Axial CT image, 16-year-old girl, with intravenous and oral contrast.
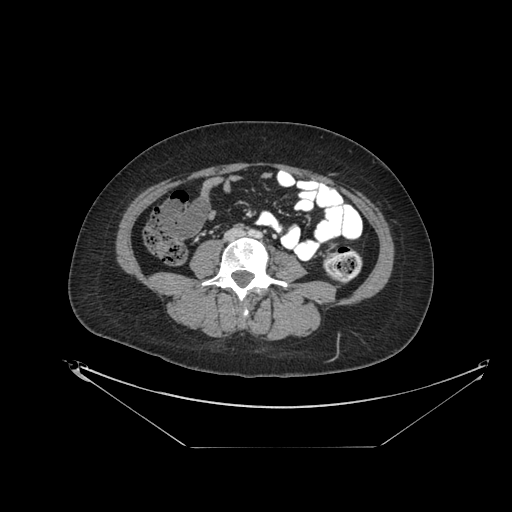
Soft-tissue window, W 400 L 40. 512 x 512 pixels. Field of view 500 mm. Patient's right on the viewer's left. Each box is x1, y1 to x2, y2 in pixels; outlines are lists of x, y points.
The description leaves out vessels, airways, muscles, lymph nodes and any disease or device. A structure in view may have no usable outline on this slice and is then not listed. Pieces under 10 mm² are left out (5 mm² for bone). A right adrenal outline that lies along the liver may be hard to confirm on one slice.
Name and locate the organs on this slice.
| Organ or tissue | Where |
|---|---|
| Large intestine | outline [176, 188, 184, 189, 189, 194, 189, 199, 182, 227, 182, 242, 186, 248, 187, 256, 183, 263, 174, 266, 162, 261, 148, 250, 143, 240, 143, 229, 155, 207, 163, 202, 171, 191]; outline [333, 241, 337, 241, 345, 247, 353, 248, 356, 250, 361, 258, 362, 264, 360, 271, 348, 281, 339, 282, 332, 279, 327, 275, 323, 268, 323, 263, 328, 248] |
| Small intestine | outline [230, 174, 242, 177, 238, 180, 233, 180, 230, 182, 230, 191, 228, 193, 223, 189, 221, 182, 213, 186, 209, 190, 208, 199, 211, 207, 216, 211, 215, 216, 211, 220, 207, 219, 196, 234, 187, 239, 184, 239, 183, 229, 186, 210, 190, 203, 201, 193, 203, 182, 206, 179, 214, 176, 227, 177]; outline [279, 170, 287, 172, 297, 180, 312, 180, 334, 188, 344, 202, 352, 206, 360, 215, 362, 231, 359, 237, 355, 239, 349, 239, 343, 235, 334, 237, 321, 243, 312, 256, 307, 261, 303, 261, 290, 248, 282, 245, 279, 240, 281, 235, 272, 227, 255, 224, 254, 221, 259, 213, 267, 210, 280, 223, 283, 234, 292, 225, 297, 224, 300, 229, 298, 238, 300, 242, 307, 238, 316, 239, 314, 230, 325, 217, 324, 208, 319, 207, 314, 201, 313, 207, 309, 210, 295, 210, 293, 207, 300, 199, 298, 193, 301, 189, 295, 184, 281, 185, 276, 178]; x1=261 y1=172 x2=272 y2=178 |
| Bones | outline [241, 238, 251, 238, 258, 241, 264, 247, 267, 255, 265, 264, 266, 275, 274, 280, 284, 282, 287, 285, 270, 283, 266, 288, 254, 286, 247, 290, 245, 295, 240, 298, 230, 287, 226, 286, 223, 288, 214, 283, 202, 284, 218, 274, 225, 250, 232, 242] with a hole [237, 270, 247, 270, 254, 276, 243, 288, 238, 286, 231, 277, 231, 274] |
| Skin surface | outline [241, 120, 309, 124, 345, 136, 373, 153, 406, 190, 429, 237, 433, 255, 433, 289, 418, 331, 393, 356, 360, 369, 326, 375, 217, 375, 181, 367, 100, 337, 84, 327, 74, 314, 68, 296, 72, 255, 86, 214, 104, 187, 133, 158, 165, 138, 198, 126] |